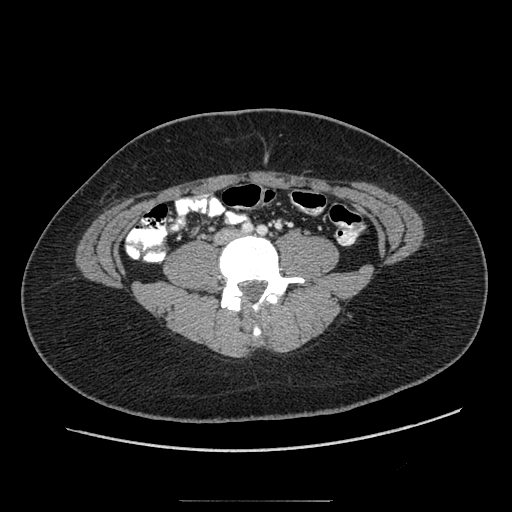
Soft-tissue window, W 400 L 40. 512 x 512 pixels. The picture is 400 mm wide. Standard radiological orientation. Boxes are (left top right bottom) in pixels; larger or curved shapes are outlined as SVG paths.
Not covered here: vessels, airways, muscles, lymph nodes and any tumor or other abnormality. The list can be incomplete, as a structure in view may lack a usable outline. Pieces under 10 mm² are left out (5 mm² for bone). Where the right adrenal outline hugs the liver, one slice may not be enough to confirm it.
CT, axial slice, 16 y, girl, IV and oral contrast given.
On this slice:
Small intestine at outline M205 193H214L224 208L233 212L246 214L248 219L241 223L227 224L225 223L222 214L211 216L200 211H191L185 219L184 226L176 231H171L170 225L176 216L174 200L181 197Z. The large intestine is at (124 202 169 262); (220 182 276 209); (289 188 326 215); (328 202 365 245). Bones at outline M247 236L263 238L270 243L276 252L278 271L283 278L298 277L302 278L303 282H289L284 291L276 295L277 300L272 303L265 298L260 301L268 284L265 280H244L237 284L242 293L238 297L240 307L236 311L229 310L221 305L227 278L221 272L220 258L228 244L235 239Z; (254 329 259 335). The skin surface is at outline M251 108L311 112L360 128L407 155L452 196L475 229L487 268L485 307L472 342L457 360L429 379L378 401L332 415L258 418L230 423H180L130 415L83 396L42 360L24 322L22 280L40 236L63 204L113 154L140 134L186 116Z.